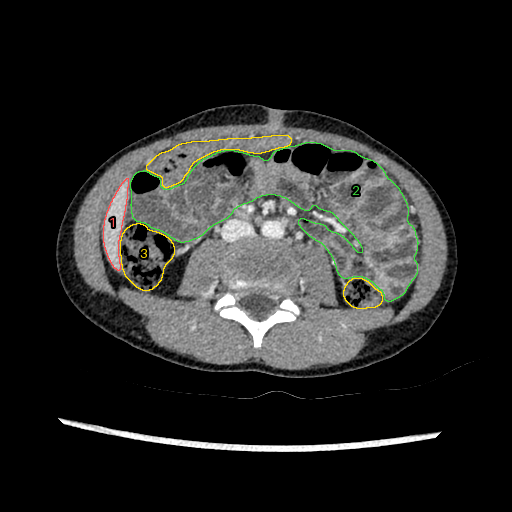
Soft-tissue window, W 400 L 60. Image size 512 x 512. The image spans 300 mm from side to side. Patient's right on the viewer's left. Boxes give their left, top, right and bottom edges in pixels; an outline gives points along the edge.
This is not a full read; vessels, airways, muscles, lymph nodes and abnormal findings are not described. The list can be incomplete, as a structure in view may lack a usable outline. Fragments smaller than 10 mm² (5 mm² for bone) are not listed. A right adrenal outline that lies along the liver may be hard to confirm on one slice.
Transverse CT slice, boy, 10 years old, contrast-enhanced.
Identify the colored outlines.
1: liver
2: small intestine
3: large intestine
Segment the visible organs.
Liver: outline (126, 178) (128, 178) (127, 199) (118, 241) (120, 269) (117, 270) (111, 264) (104, 247) (103, 225) (110, 202) (119, 186)
Small intestine: outline (305, 142) (321, 143) (334, 150) (351, 150) (373, 160) (399, 188) (407, 203) (407, 220) (414, 228) (418, 242) (414, 256) (417, 273) (399, 297) (387, 301) (382, 291) (368, 279) (361, 276) (343, 278) (338, 274) (331, 255) (300, 227) (298, 220) (304, 218) (323, 224) (343, 236) (358, 252) (362, 248) (331, 212) (315, 205) (304, 210) (279, 195) (262, 195) (238, 206) (227, 218) (199, 237) (184, 242) (132, 217) (130, 181) (138, 171) (145, 170) (159, 177) (160, 185) (169, 189) (183, 183) (199, 161) (216, 152) (234, 150) (267, 160) (276, 150)
Large intestine: outline (136, 223) (143, 224) (148, 229) (165, 235) (174, 246) (174, 254) (165, 265) (161, 280) (149, 290) (142, 290) (136, 287) (125, 276) (121, 264) (120, 240) (122, 233) (127, 227); outline (271, 135) (288, 135) (291, 142) (287, 146) (261, 153) (238, 149) (214, 151) (195, 161) (180, 182) (168, 187) (162, 185) (162, 178) (159, 175) (146, 169) (146, 165) (156, 155) (181, 143); outline (352, 278) (362, 278) (368, 281) (376, 289) (380, 291) (382, 295) (381, 303) (375, 307) (366, 308) (356, 308) (351, 306) (345, 300) (343, 296) (343, 290) (347, 282)
Bones: outline (228, 293) (235, 299) (235, 303) (233, 305) (244, 312) (250, 319) (257, 322) (262, 322) (276, 311) (281, 310) (282, 308) (280, 307) (280, 304) (286, 299) (289, 299) (298, 308) (299, 313) (294, 315) (295, 319) (292, 321) (278, 322) (271, 326) (263, 335) (261, 345) (259, 347) (255, 347) (253, 343) (253, 337) (244, 325) (236, 320) (221, 316) (219, 314) (220, 310) (215, 309) (218, 300)
Skin surface: outline (233, 104) (304, 110) (344, 121) (399, 155) (433, 188) (453, 227) (457, 267) (445, 306) (415, 342) (371, 365) (322, 377) (280, 377) (255, 371) (205, 371) (172, 363) (114, 337) (74, 305) (60, 280) (56, 246) (64, 215) (81, 186) (105, 161) (135, 141) (198, 112)